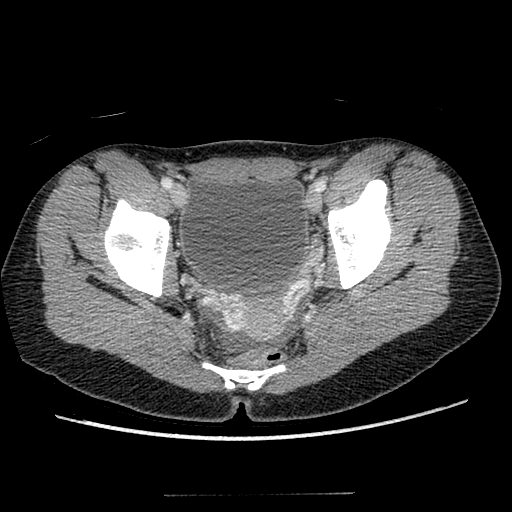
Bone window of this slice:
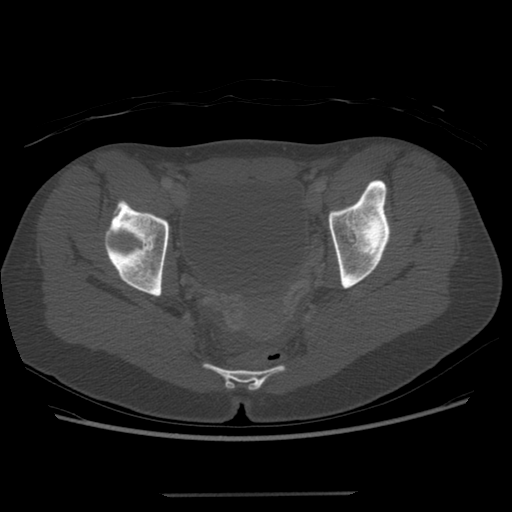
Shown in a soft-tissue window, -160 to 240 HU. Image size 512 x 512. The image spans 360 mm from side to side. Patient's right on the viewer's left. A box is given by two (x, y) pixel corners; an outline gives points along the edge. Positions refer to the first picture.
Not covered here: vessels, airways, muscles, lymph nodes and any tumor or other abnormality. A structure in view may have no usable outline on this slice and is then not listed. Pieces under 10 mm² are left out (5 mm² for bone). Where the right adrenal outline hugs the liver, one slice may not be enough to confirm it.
Axial CT, 16-year-old girl, with intravenous and oral contrast.
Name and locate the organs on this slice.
Bladder at outline (193, 175) (227, 183) (256, 180) (276, 184) (293, 180) (303, 186) (308, 216) (308, 250) (300, 275) (289, 287) (267, 296) (226, 292) (205, 282) (191, 269) (181, 247) (180, 223) (188, 180). Rectum at (226, 345)-(285, 366). The uterus with cervix is at (231, 290)-(299, 343). Bone at outline (121, 200) (138, 211) (150, 212) (164, 219) (169, 225) (169, 239) (159, 295) (152, 295) (127, 284) (120, 278) (108, 259) (105, 234) with a hole (117, 232) (129, 233) (135, 239) (135, 246) (131, 252) (123, 254) (107, 245) (108, 236); (119, 246)-(125, 249); outline (206, 363) (227, 370) (265, 370) (278, 365) (282, 365) (284, 369) (282, 371) (270, 375) (256, 389) (250, 389) (247, 383) (239, 381) (235, 381) (233, 383) (233, 386) (231, 388) (228, 388) (226, 386) (225, 379) (220, 374) (204, 367) (204, 364); outline (372, 180) (382, 181) (387, 189) (385, 208) (390, 228) (389, 240) (382, 258) (372, 272) (351, 287) (344, 288) (340, 283) (328, 219) (334, 211) (355, 202). Body surface (skin) at outline (374, 137) (402, 140) (423, 148) (446, 162) (459, 175) (491, 241) (501, 275) (499, 298) (489, 320) (470, 339) (400, 388) (359, 407) (315, 419) (263, 423) (239, 413) (222, 423) (188, 423) (145, 415) (95, 399) (35, 369) (22, 357) (1, 295) (1, 264) (33, 197) (48, 180) (74, 160) (112, 144) (179, 148) (224, 140) (328, 144).